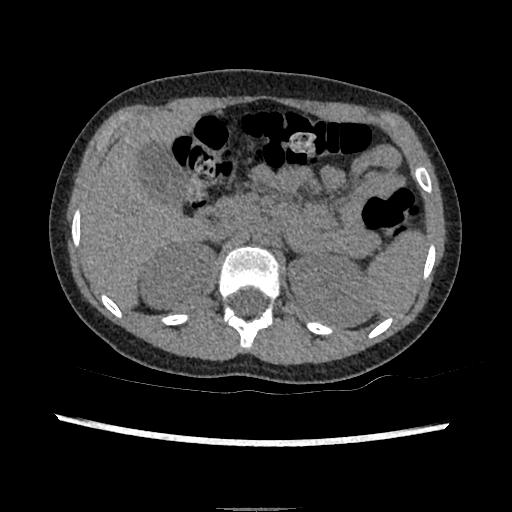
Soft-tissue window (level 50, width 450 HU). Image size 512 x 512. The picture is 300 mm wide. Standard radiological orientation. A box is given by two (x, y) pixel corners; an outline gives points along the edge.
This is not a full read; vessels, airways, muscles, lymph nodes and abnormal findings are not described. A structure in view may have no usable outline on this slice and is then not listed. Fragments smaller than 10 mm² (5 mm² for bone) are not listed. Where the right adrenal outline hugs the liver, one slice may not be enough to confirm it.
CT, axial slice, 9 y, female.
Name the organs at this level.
Spinal canal, liver, gallbladder, spleen, pancreas, duodenum, small intestine, large intestine, right kidney and left kidney.
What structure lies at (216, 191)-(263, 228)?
Pancreas.
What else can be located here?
- Spinal canal: (231, 287)-(265, 314)
- Liver: outline (166, 112) (198, 116) (187, 131) (176, 134) (169, 143) (155, 136) (140, 143) (133, 160) (137, 187) (150, 203) (177, 210) (194, 222) (205, 239) (174, 241) (153, 251) (139, 271) (137, 304) (128, 308) (103, 292) (88, 270) (82, 243) (84, 216) (98, 170) (113, 144) (138, 120)
- Gallbladder: outline (150, 138) (163, 141) (183, 171) (185, 190) (183, 199) (176, 206) (168, 207) (152, 202) (139, 187) (135, 170) (136, 157) (141, 144)
- Spleen: outline (408, 230) (418, 230) (426, 238) (423, 265) (409, 298) (395, 312) (385, 316) (378, 311) (368, 269) (372, 261) (393, 240)
- Duodenum: (196, 206)-(228, 240)
- Small intestine: outline (378, 145) (391, 146) (400, 153) (402, 160) (398, 169) (405, 181) (387, 194) (368, 194) (359, 206) (359, 220) (367, 231) (379, 236) (378, 247) (362, 258) (340, 252) (312, 254) (295, 251) (268, 214) (271, 205) (282, 202) (286, 197) (279, 191) (255, 183) (251, 169) (259, 164) (276, 174) (285, 166) (298, 166) (310, 169) (319, 181) (321, 168) (331, 165) (347, 176) (353, 161)
- Large intestine: outline (205, 114) (217, 115) (227, 125) (229, 139) (226, 145) (232, 149) (236, 169) (228, 182) (211, 184) (207, 188) (207, 202) (195, 208) (186, 200) (186, 173) (174, 157) (171, 144) (176, 136) (187, 133); outline (261, 108) (290, 110) (314, 120) (365, 122) (373, 130) (373, 141) (369, 148) (356, 154) (325, 154) (314, 165) (286, 164) (273, 169) (253, 154) (254, 148) (266, 140) (248, 137) (238, 126) (241, 114); (360, 186)-(421, 237)
- Right kidney: outline (184, 242) (202, 244) (215, 252) (216, 261) (209, 279) (201, 292) (181, 307) (172, 309) (152, 307) (145, 302) (141, 294) (141, 274) (144, 264) (161, 248)
- Left kidney: outline (323, 254) (345, 258) (356, 265) (367, 278) (373, 292) (374, 308) (365, 321) (351, 326) (329, 324) (313, 316) (296, 298) (288, 278) (289, 264) (301, 257)
- Bones: (72, 211)-(80, 245); (102, 295)-(121, 317); (162, 314)-(187, 324); (220, 247)-(278, 298); outline (226, 308) (229, 308) (236, 317) (246, 323) (249, 323) (255, 319) (259, 319) (264, 312) (270, 308) (271, 323) (264, 328) (260, 328) (253, 338) (251, 344) (248, 347) (244, 347) (241, 345) (241, 338) (239, 332) (224, 319); (307, 322)-(331, 334); (369, 318)-(391, 337); (416, 168)-(431, 191); (424, 246)-(435, 277)
- Skin surface: outline (233, 68) (320, 76) (393, 96) (420, 118) (441, 154) (455, 188) (461, 219) (461, 246) (455, 278) (443, 305) (427, 328) (407, 348) (377, 369) (321, 385) (292, 385) (241, 376) (187, 377) (166, 373) (127, 358) (105, 342) (80, 318) (62, 289) (50, 251) (48, 223) (58, 175) (82, 129) (108, 101) (133, 86) (169, 76)